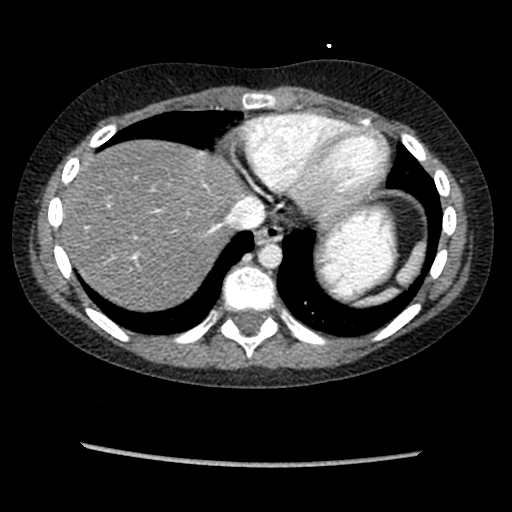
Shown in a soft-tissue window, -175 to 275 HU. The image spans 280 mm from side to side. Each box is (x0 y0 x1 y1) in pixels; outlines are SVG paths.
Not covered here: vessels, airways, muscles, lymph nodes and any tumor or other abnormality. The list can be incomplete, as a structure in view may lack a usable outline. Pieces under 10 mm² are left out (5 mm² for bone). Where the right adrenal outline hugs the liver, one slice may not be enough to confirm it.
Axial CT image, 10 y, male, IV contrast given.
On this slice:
Liver at outline M138 139L173 142L207 152L223 161L238 176L248 193L232 209L231 234L196 290L183 301L157 310L132 309L103 296L73 262L62 234L66 196L84 166L102 152Z. Right lung at outline M241 232L251 234L252 248L244 251L236 261L232 263L228 261L224 264L226 269L221 277V285L216 299L207 312L190 327L167 333L138 331L113 319L90 295L91 292L95 293L106 302L133 314H156L177 308L197 293L222 253Z; outline M211 111L233 112L235 114L202 147L163 137H132L110 142L125 128L161 114Z. Heart at outline M282 112L326 114L380 133L393 150L387 173L373 189L320 219H306L283 210L242 177L230 161L224 145L228 132L240 122Z. Spinal canal at (235 313 261 331). Esophagus at (254 225 283 244). Left lung at outline M300 230L313 231L310 248L313 279L323 294L336 304L355 310L375 308L393 301L417 282L415 293L385 322L357 335L332 333L321 329L312 320L303 321L290 310L278 290V273L284 258L282 242L286 236Z; outline M399 146H402L415 159L433 181L439 200L441 227L435 253L428 266H426V259L428 256L429 223L426 208L409 191L402 187H390L387 184L392 169L398 160Z. The stomach is at outline M373 203L387 205L393 216L397 247L393 272L382 284L358 296L343 298L332 295L318 275L320 241L340 218Z. Spleen at outline M419 242H422L424 244L421 263L416 274L404 289L394 297L381 303L361 307L353 306L354 303L373 296L389 288L393 284L400 270L408 260L413 248Z. Bones at (48 198 62 226); (54 246 70 277); (62 158 79 183); outline M88 308L99 312L114 323L126 335L127 339L121 340L99 326L88 315L86 311Z; (90 125 115 146); outline M212 310H215L220 314L219 318L196 340L191 342H180L177 340L180 336L201 324L208 317Z; outline M268 318H271L275 322L277 325L276 330L270 336L264 338L257 344L252 350L250 356L247 355L246 349L240 343L224 335L221 329L222 326L228 320H230L237 328L238 333L241 336L246 338L254 337L258 334L262 324Z; (224 266 277 310); (243 93 275 108); outline M284 311L297 323L320 338L321 342L314 344L296 337L282 317V313Z; outline M415 304L419 306V309L417 313L406 323L386 337L381 339L374 338L403 311Z; outline M404 134L411 136L421 145L425 153V159H418L406 147L402 141V137Z; (430 250 446 278); (434 170 449 195); (443 207 456 234). Skin surface: outline M318 59L372 64L411 81L444 110L475 155L491 199L493 250L481 296L458 325L415 355L363 375L298 387L240 389L180 383L118 367L77 348L40 317L28 301L14 266L11 243L14 203L34 148L76 97L112 74L147 64L187 62L258 68Z.